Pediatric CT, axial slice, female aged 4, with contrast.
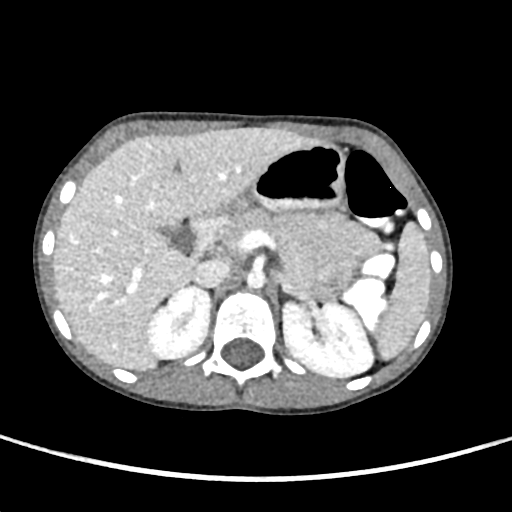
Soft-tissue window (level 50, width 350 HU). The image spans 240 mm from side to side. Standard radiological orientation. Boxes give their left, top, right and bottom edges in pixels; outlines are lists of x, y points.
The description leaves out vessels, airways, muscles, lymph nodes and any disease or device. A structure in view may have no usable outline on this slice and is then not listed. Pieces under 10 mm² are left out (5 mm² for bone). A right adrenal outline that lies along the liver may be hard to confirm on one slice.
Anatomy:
| Structure | Location |
|---|---|
| Vertebral canal | left=228, top=342, right=256, bottom=367 |
| Liver | outline (238, 128) (280, 129) (323, 142) (294, 147) (274, 156) (240, 192) (223, 204) (201, 215) (159, 228) (156, 231) (165, 238) (169, 248) (193, 260) (196, 265) (192, 279) (162, 298) (147, 319) (145, 340) (157, 365) (150, 369) (133, 369) (102, 360) (77, 337) (56, 291) (55, 243) (68, 204) (92, 168) (126, 142) (144, 136) (190, 136); area 64.4 cm² |
| Gallbladder | left=172, top=227, right=194, bottom=247 |
| Spleen | outline (409, 221) (419, 226) (427, 247) (428, 300) (423, 317) (408, 342) (396, 355) (384, 359) (376, 348) (376, 334) (388, 311) (399, 262) (398, 241); area 9.5 cm² |
| Stomach | outline (322, 144) (332, 145) (341, 152) (344, 193) (342, 203) (278, 213) (267, 209) (250, 195) (259, 174) (276, 157) (291, 150); area 11.0 cm² |
| Pancreas | outline (255, 209) (262, 209) (267, 213) (273, 224) (275, 232) (273, 234) (270, 234) (261, 227) (252, 227) (248, 229) (238, 241) (239, 247) (247, 254) (245, 257) (240, 258) (235, 255) (226, 245) (223, 235) (224, 230) (233, 219) (241, 214); left=314, top=286, right=333, bottom=301; area 3.2 cm² |
| Duodenum | outline (219, 210) (224, 210) (227, 214) (227, 221) (221, 231) (220, 241) (211, 246) (199, 259) (197, 259) (190, 254) (196, 241) (196, 232) (192, 226) (192, 221) (196, 218) (211, 214); area 2.5 cm² |
| Small bowel | outline (324, 210) (350, 216) (377, 233) (381, 239) (379, 249) (359, 260) (355, 272) (338, 292) (322, 283) (317, 283) (309, 291) (291, 284) (282, 273) (278, 255) (274, 215); area 14.1 cm² |
| Large bowel | outline (355, 148) (367, 150) (378, 159) (409, 203) (407, 214) (398, 217) (394, 223) (396, 258) (384, 284) (387, 305) (373, 332) (367, 329) (358, 313) (340, 298) (361, 263) (377, 253) (384, 244) (383, 237) (376, 230) (352, 216) (347, 209) (343, 163) (346, 155); area 14.4 cm² |
| Right kidney | outline (190, 286) (204, 290) (208, 294) (210, 311) (207, 333) (200, 345) (187, 355) (171, 359) (158, 357) (152, 352) (148, 343) (147, 331) (150, 320) (154, 312) (165, 305) (174, 293); area 7.6 cm² |
| Left kidney | outline (290, 300) (307, 309) (312, 335) (322, 343) (330, 338) (331, 332) (321, 307) (334, 302) (352, 309) (373, 352) (371, 365) (355, 375) (337, 378) (316, 373) (301, 364) (288, 350) (284, 341) (283, 307); area 10.8 cm² |
| Bone | left=42, top=231, right=54, bottom=254; left=54, top=310, right=71, bottom=338; left=60, top=182, right=75, bottom=203; left=113, top=369, right=136, bottom=382; left=185, top=352, right=204, bottom=365; outline (238, 293) (259, 297) (267, 304) (275, 334) (271, 347) (272, 358) (280, 368) (277, 372) (270, 369) (261, 375) (246, 378) (241, 383) (228, 374) (215, 371) (206, 374) (203, 368) (203, 364) (214, 351) (214, 330) (220, 307) (226, 299) with a hole (238, 336) (251, 338) (265, 351) (265, 357) (259, 363) (243, 372) (231, 367) (220, 356) (221, 347); left=285, top=359, right=304, bottom=373; left=347, top=377, right=370, bottom=390; left=414, top=321, right=429, bottom=347; left=417, top=209, right=430, bottom=229; left=430, top=251, right=442, bottom=272 |
| Body surface (skin) | outline (143, 111) (336, 116) (366, 122) (385, 133) (401, 150) (433, 197) (445, 223) (451, 248) (452, 281) (447, 313) (437, 338) (415, 369) (395, 386) (369, 399) (342, 409) (310, 415) (185, 411) (158, 407) (121, 395) (83, 372) (61, 348) (42, 311) (34, 280) (34, 231) (50, 188) (80, 148) (109, 122) |